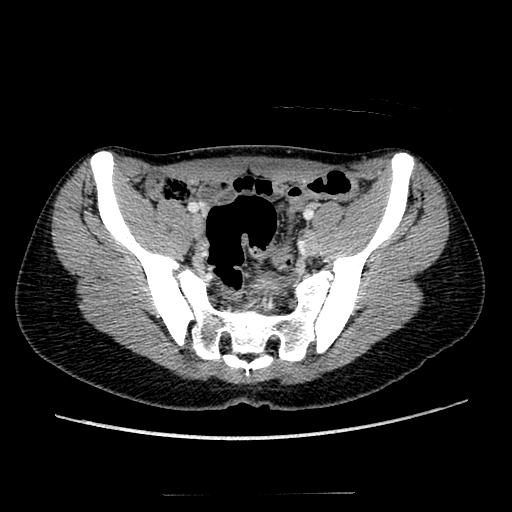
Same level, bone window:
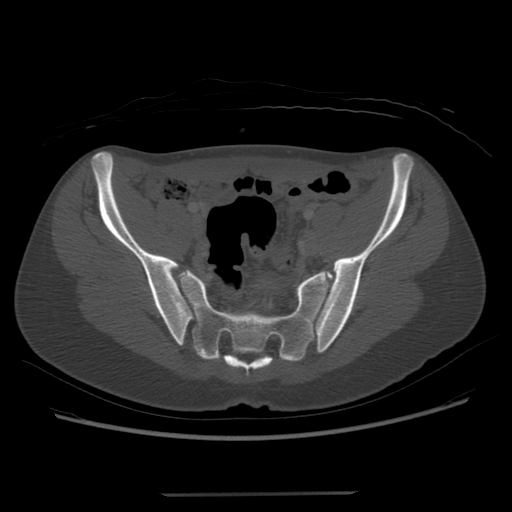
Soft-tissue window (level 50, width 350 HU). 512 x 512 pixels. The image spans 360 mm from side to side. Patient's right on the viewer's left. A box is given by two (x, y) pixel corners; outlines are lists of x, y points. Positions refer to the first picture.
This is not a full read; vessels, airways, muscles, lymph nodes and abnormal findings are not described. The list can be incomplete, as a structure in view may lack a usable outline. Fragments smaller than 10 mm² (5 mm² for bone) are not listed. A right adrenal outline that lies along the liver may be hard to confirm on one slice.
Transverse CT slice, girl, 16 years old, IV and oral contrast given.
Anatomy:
Small intestine: outline (166, 175) (180, 176) (190, 182) (197, 179) (228, 180) (238, 175) (273, 178) (279, 183) (281, 193) (277, 197) (272, 197) (245, 190) (237, 192) (226, 201) (189, 201) (174, 204) (158, 198) (150, 185). The large intestine is at outline (332, 167) (342, 168) (352, 175) (357, 187) (353, 197) (308, 200) (293, 223) (293, 268) (281, 271) (269, 256) (257, 259) (248, 251) (244, 288) (233, 297) (228, 295) (205, 263) (208, 248) (204, 217) (207, 209) (214, 204) (229, 203) (244, 193) (275, 200) (286, 188). Uterus and cervix: outline (262, 273) (275, 274) (284, 280) (287, 284) (286, 294) (280, 297) (272, 297) (250, 292) (247, 288) (248, 282) (257, 275). Bones at outline (98, 152) (108, 152) (112, 156) (112, 186) (124, 223) (142, 248) (168, 256) (177, 263) (171, 272) (184, 297) (178, 276) (187, 269) (204, 283) (207, 299) (215, 310) (264, 317) (291, 314) (298, 304) (296, 288) (301, 282) (322, 270) (334, 275) (333, 263) (338, 257) (356, 255) (365, 249) (379, 227) (388, 202) (392, 159) (396, 154) (405, 153) (412, 158) (413, 166) (401, 219) (390, 236) (366, 258) (355, 306) (325, 350) (319, 352) (316, 349) (315, 336) (307, 344) (301, 359) (282, 359) (279, 355) (281, 339) (273, 333) (262, 342) (261, 354) (255, 351) (236, 352) (232, 336) (223, 330) (217, 341) (219, 357) (205, 359) (193, 347) (195, 317) (188, 322) (183, 343) (179, 345) (153, 305) (141, 262) (102, 221) (90, 162); outline (228, 354) (235, 356) (239, 360) (244, 361) (248, 364) (266, 355) (270, 356) (272, 360) (268, 365) (264, 367) (255, 369) (251, 367) (247, 370) (246, 373) (246, 370) (243, 367) (232, 367) (224, 361) (223, 357). Skin surface at outline (237, 144) (275, 144) (328, 152) (400, 148) (424, 159) (451, 192) (481, 258) (485, 293) (481, 312) (470, 331) (416, 370) (372, 395) (341, 405) (300, 411) (253, 405) (234, 405) (208, 411) (161, 409) (101, 391) (43, 359) (20, 329) (14, 298) (18, 273) (36, 221) (65, 172) (84, 155) (108, 146) (167, 154).